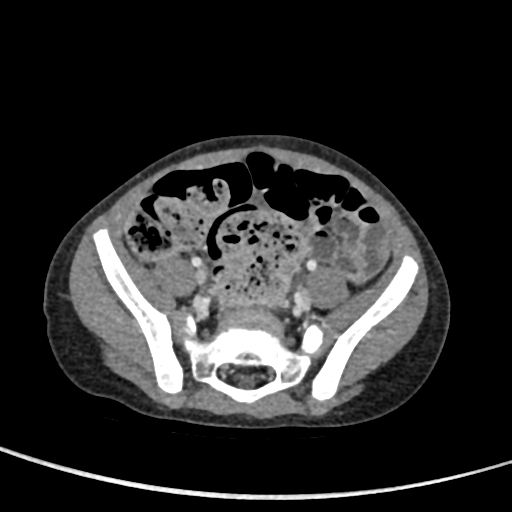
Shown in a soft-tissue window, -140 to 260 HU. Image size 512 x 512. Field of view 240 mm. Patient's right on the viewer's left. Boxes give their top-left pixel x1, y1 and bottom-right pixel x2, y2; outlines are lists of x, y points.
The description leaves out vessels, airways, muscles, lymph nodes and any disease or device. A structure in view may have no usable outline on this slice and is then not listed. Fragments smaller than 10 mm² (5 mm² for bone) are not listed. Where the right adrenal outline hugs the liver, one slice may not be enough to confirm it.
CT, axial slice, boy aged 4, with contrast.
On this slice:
Small bowel: outline [253, 150, 266, 151, 295, 166, 335, 172, 352, 181, 376, 207, 389, 234, 389, 254, 381, 269, 369, 279, 355, 283, 329, 264, 308, 256, 302, 226, 291, 217, 271, 210, 256, 191, 245, 159, 246, 154]. Large bowel at outline [235, 160, 246, 165, 253, 183, 253, 195, 243, 203, 288, 218, 301, 228, 305, 251, 294, 267, 290, 268, 256, 248, 213, 260, 206, 253, 204, 240, 194, 249, 153, 262, 142, 260, 131, 250, 125, 236, 126, 222, 133, 208, 160, 176, 177, 168, 199, 168]. Rectum at outline [252, 250, 287, 267, 291, 277, 287, 294, 278, 304, 270, 307, 224, 305, 212, 288, 211, 268, 220, 260]. The bone is at outline [101, 229, 107, 230, 117, 256, 138, 291, 167, 319, 172, 349, 182, 371, 181, 389, 175, 393, 165, 391, 159, 386, 147, 340, 136, 318, 116, 293, 105, 274, 93, 237]; outline [230, 328, 264, 331, 276, 338, 286, 351, 297, 356, 307, 356, 309, 364, 302, 377, 298, 382, 252, 402, 238, 401, 207, 382, 196, 380, 191, 353, 185, 341, 208, 345] with a hole [227, 362, 269, 365, 275, 370, 276, 377, 254, 390, 235, 388, 220, 381, 215, 375, 215, 369]; x1=186 y1=316 x2=195 y2=334; x1=302 y1=325 x2=322 y2=353; outline [405, 256, 409, 256, 417, 264, 417, 271, 405, 296, 354, 346, 332, 396, 323, 400, 317, 399, 312, 395, 313, 381, 337, 339, 376, 302, 397, 273]. The body surface (skin) is at outline [242, 135, 304, 138, 349, 157, 391, 191, 433, 248, 449, 293, 450, 316, 445, 342, 424, 384, 391, 413, 366, 423, 331, 429, 240, 431, 194, 426, 151, 418, 86, 393, 65, 376, 54, 359, 46, 332, 44, 287, 52, 258, 72, 226, 121, 184, 169, 154, 203, 140].